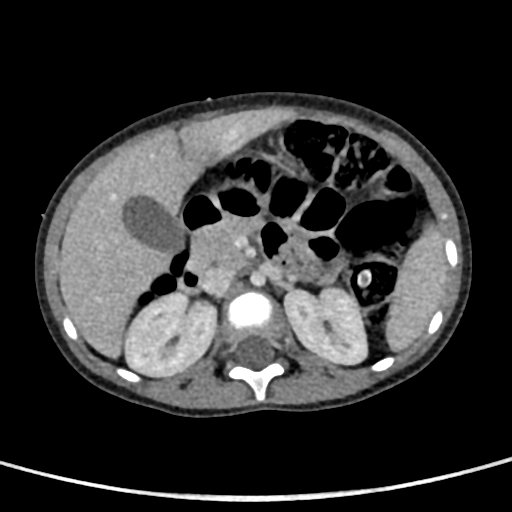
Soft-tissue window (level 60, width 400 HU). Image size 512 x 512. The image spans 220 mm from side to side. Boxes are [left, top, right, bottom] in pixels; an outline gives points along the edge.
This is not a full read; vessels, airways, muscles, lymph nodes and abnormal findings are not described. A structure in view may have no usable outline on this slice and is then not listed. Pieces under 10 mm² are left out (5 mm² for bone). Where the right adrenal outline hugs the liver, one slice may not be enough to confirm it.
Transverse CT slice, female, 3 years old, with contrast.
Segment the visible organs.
Spinal canal: [237, 336, 273, 368]
Liver: outline 262,109 295,113 204,168 184,191 177,209 142,191 129,193 118,202 117,218 126,235 144,248 166,255 168,261 152,276 131,305 118,356 109,357 102,353 78,328 60,285 64,235 81,196 109,162 137,144 167,131 177,131 228,114
Gallbladder: outline 134,193 149,195 162,202 172,212 183,233 183,243 179,250 173,253 156,251 139,243 124,230 119,217 120,203 125,197
Spleen: outline 427,220 435,223 441,238 445,265 443,290 434,311 418,336 405,348 393,351 387,340 392,303 406,254 420,237
Stomach: [213, 184, 263, 219]; [273, 165, 283, 179]
Pancreas: [191, 219, 259, 269]
Duodenum: [180, 263, 201, 294]; [181, 194, 223, 233]
Small intestine: outline 243,154 269,162 273,182 282,175 302,178 313,186 333,188 346,199 346,208 332,232 342,253 333,275 303,280 264,257 258,243 261,226 267,219 264,202 249,185 227,180 221,172 227,161
Large intestine: outline 185,248 189,250 190,255 181,271 178,279 177,289 175,291 158,296 143,306 138,305 138,297 147,288 153,278 158,273 168,267 170,260 174,254; outline 296,117 337,122 373,137 407,168 412,177 411,190 404,195 375,195 367,191 346,193 315,181 280,147 279,126; outline 367,198 407,198 416,208 416,223 399,262 389,310 384,321 374,328 366,323 350,290 350,262 334,236 334,230 345,213 355,203
Right kidney: outline 173,293 183,294 190,304 199,299 212,304 216,315 213,335 203,353 182,370 167,376 142,374 130,367 126,360 126,333 132,321 147,305
Left kidney: outline 327,287 339,288 346,292 360,312 366,338 366,355 357,363 336,363 310,350 299,339 286,314 284,297 288,293 304,290 317,298
Skeleton: [64, 318, 76, 338]; [118, 369, 138, 381]; [229, 292, 271, 327]; outline 274,363 279,364 283,368 283,372 273,376 268,381 265,387 264,397 260,400 257,398 254,388 248,382 241,378 233,378 229,374 231,370 238,366 247,368 254,372 259,372; [373, 358, 393, 370]; [429, 312, 442, 333]; [446, 240, 457, 265]
Outer skin contour: outline 268,90 321,94 365,106 408,130 435,156 459,194 471,237 471,284 453,334 443,349 412,377 362,401 321,411 257,411 223,417 182,417 137,405 97,387 61,353 46,326 38,300 35,252 40,224 53,194 67,174 94,147 145,116 184,102